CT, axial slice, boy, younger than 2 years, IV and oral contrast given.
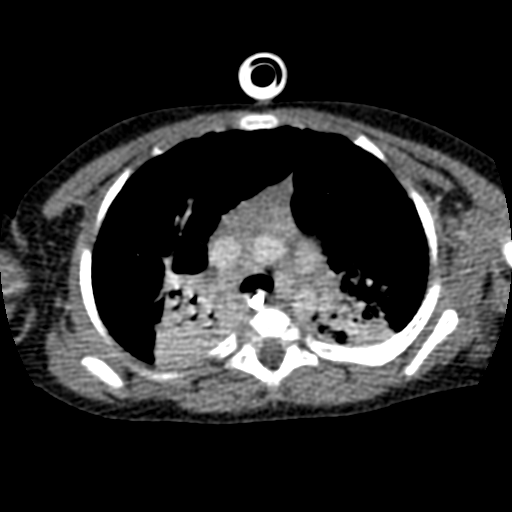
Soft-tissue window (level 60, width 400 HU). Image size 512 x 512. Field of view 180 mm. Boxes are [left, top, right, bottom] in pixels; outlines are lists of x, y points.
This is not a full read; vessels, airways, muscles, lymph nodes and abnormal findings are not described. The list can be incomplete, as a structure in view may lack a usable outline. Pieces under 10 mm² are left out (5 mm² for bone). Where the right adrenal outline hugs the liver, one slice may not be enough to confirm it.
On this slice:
The right lung is at outline 277,128 281,131 280,179 240,200 220,216 205,242 206,263 201,270 178,272 173,268 170,256 162,259 163,275 158,295 162,309 153,325 152,359 146,361 135,356 110,333 98,310 92,286 94,248 113,201 145,163 180,143 209,133. The thymus is at outline 285,180 290,181 287,206 291,221 299,232 297,236 291,237 268,230 257,232 232,231 214,235 219,223 229,213 261,192. Esophagus at [244, 292, 273, 310]. Spinal canal: [259, 338, 284, 363]. Left lung at outline 287,126 347,139 384,165 412,203 425,238 427,275 419,304 403,326 394,326 380,303 379,298 387,289 385,284 376,285 359,267 352,274 335,270 329,263 325,242 318,232 304,230 297,223 292,210 293,174 284,175 282,172 282,130. The bones are at outline 84,250 87,250 90,254 91,292 95,311 103,329 104,335 102,335 98,331 91,320 82,297 79,273 81,256; [82, 357, 121, 387]; outline 126,171 128,171 127,177 107,206 102,217 98,221 98,213 106,194 119,177; [152, 146, 162, 154]; [209, 333, 236, 357]; outline 435,284 439,286 439,292 425,324 401,352 381,365 332,360 316,354 316,364 295,367 277,384 268,384 253,374 230,365 232,358 245,344 250,344 255,349 257,360 271,372 275,372 280,367 286,349 291,345 294,344 301,351 314,354 306,340 308,337 315,341 351,348 380,344 402,331 410,323; [240, 114, 278, 128]; outline 261,306 264,306 266,308 274,308 285,314 289,319 290,324 287,326 287,328 289,329 292,326 296,328 298,332 298,337 296,339 284,341 280,337 266,336 254,341 252,338 258,337 260,335 252,326 250,320 255,316 258,312 258,309; [355, 136, 383, 158]; outline 449,309 455,312 458,319 455,327 433,347 413,373 409,375 407,374 405,372 406,368 412,362 424,343 433,332 442,314; outline 412,192 415,192 422,199 432,218 434,233 436,237 435,258 432,254 432,248 430,245 429,238 411,194. Skin surface at outline 268,99 345,101 387,108 432,124 479,149 492,160 505,205 510,210 511,271 499,333 478,380 466,387 353,415 234,424 110,419 77,409 42,390 26,368 8,318 0,267 0,241 5,217 16,209 27,190 67,154 121,120 162,108.